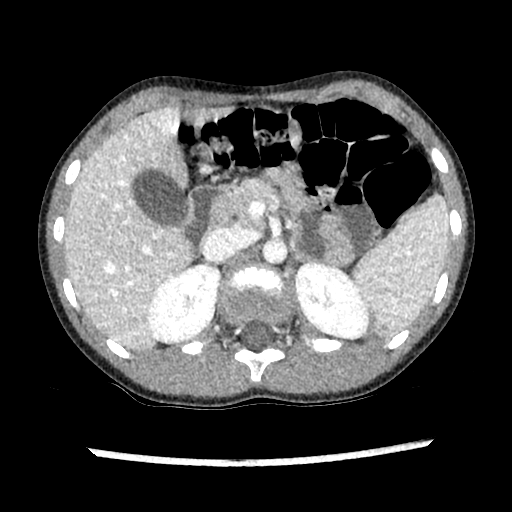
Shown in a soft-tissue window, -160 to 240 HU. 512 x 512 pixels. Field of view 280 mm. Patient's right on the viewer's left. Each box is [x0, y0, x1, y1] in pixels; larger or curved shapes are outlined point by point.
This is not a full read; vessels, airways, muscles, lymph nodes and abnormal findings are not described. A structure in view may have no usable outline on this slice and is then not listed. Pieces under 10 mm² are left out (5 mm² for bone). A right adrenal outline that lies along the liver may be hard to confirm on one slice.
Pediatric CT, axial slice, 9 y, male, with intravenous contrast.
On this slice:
The spinal canal is at [239, 319, 276, 352]. Liver at outline 161,106 233,107 210,117 181,115 178,118 174,140 184,166 184,187 157,165 138,168 128,180 127,193 139,213 152,224 179,231 192,248 189,263 163,280 151,294 146,318 156,343 148,351 136,352 99,331 82,310 65,262 65,224 78,174 96,147 126,121. The gallbladder is at outline 146,167 156,167 163,170 188,197 190,214 182,227 167,227 152,221 140,211 132,200 129,189 130,180 137,171. Spleen: outline 436,194 443,198 449,224 447,252 439,279 419,315 403,330 382,339 374,331 373,317 352,273 359,260 379,244 407,211. Pancreas: outline 253,179 260,180 270,186 279,199 279,203 277,204 271,204 258,198 252,199 249,202 249,214 262,221 265,227 262,230 255,230 244,226 216,226 214,224 214,214 219,201 245,181. Duodenum: outline 225,184 234,184 236,187 224,194 217,201 212,216 213,227 201,244 199,256 194,259 193,246 182,231 182,228 189,222 191,217 192,203 189,192 194,186 198,185. Small intestine at outline 400,133 409,136 411,145 395,160 370,169 360,182 363,202 383,231 379,241 348,270 323,261 293,258 283,236 283,219 278,212 280,196 268,182 260,179 260,174 264,170 292,164 299,149 313,141 336,139 351,144. Large intestine: outline 342,96 369,102 398,121 401,130 389,135 347,141 333,136 310,139 297,147 289,163 251,170 204,165 176,139 182,117 208,120 244,106 284,110 302,102; outline 408,148 417,150 428,158 433,174 432,180 423,195 389,228 385,229 379,226 371,208 364,200 362,182 369,172 394,162. Right kidney: outline 199,264 209,264 220,272 211,322 198,334 182,342 169,343 158,339 152,332 149,322 149,306 154,293 174,275. Left kidney: outline 309,262 338,268 352,281 368,313 368,324 363,335 356,338 332,335 317,328 307,318 297,296 295,276 299,267. The skeleton is at [53, 217, 64, 241]; [63, 278, 77, 307]; [65, 160, 80, 184]; [106, 339, 129, 357]; [182, 341, 202, 354]; [232, 266, 281, 290]; outline 268,348 277,349 282,352 284,356 278,360 270,362 264,368 259,381 253,381 250,377 251,373 249,367 245,363 238,361 234,356 237,352 242,349 258,354; [312, 338, 341, 352]; [387, 330, 408, 348]; [431, 148, 447, 172]; [434, 273, 448, 302]; [449, 210, 461, 235]. Outer skin contour: outline 334,71 365,72 397,86 441,130 461,163 473,209 474,243 463,291 444,327 392,380 351,401 295,405 272,399 253,399 217,409 192,409 150,401 121,388 67,334 42,276 38,252 40,209 50,176 67,147 107,102 129,86 149,78 182,76 229,84 266,85.